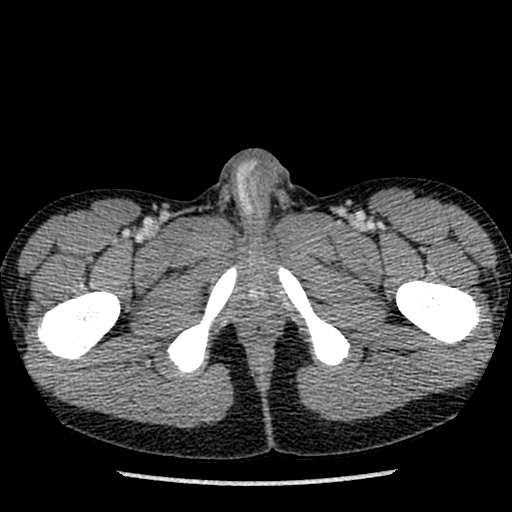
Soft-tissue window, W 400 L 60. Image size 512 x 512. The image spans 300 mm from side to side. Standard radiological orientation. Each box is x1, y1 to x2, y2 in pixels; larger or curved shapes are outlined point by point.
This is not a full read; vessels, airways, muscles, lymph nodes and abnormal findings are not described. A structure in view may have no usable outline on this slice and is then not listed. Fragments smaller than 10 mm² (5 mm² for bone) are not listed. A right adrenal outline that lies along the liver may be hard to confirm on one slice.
Transverse CT slice, 12 y, male, with intravenous and oral contrast.
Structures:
[{"structure": "right proximal femur", "location": ["outline [95, 291, 107, 292, 117, 298, 119, 313, 114, 323, 77, 357, 62, 357, 50, 351, 44, 345, 40, 335, 40, 321, 43, 316, 63, 302]"], "area": "12.8 cm²"},
{"structure": "left proximal femur", "location": ["outline [420, 281, 459, 290, 473, 299, 476, 307, 476, 324, 465, 337, 454, 342, 442, 341, 421, 328, 399, 309, 396, 303, 398, 289, 408, 282]"], "area": "12.2 cm²"},
{"structure": "other bones", "location": ["outline [230, 269, 235, 271, 235, 282, 227, 300, 208, 324, 203, 360, 192, 371, 182, 371, 170, 358, 168, 349, 183, 331, 202, 321, 212, 289, 218, 280]", "outline [283, 268, 297, 280, 305, 293, 312, 311, 320, 319, 334, 327, 347, 341, 349, 345, 347, 354, 338, 363, 329, 365, 316, 356, 306, 320, 286, 294, 280, 281, 279, 271]"]},
{"structure": "skin surface", "location": ["outline [253, 148, 273, 155, 298, 184, 318, 194, 330, 194, 360, 182, 388, 177, 424, 178, 448, 184, 477, 202, 510, 242, 510, 298, 495, 345, 471, 393, 442, 427, 400, 445, 347, 457, 308, 459, 271, 454, 233, 463, 195, 463, 137, 455, 86, 439, 69, 429, 46, 402, 20, 355, 1, 298, 1, 257, 22, 227, 54, 200, 87, 190, 122, 188, 166, 198, 192, 198, 217, 178, 234, 155]"]}]